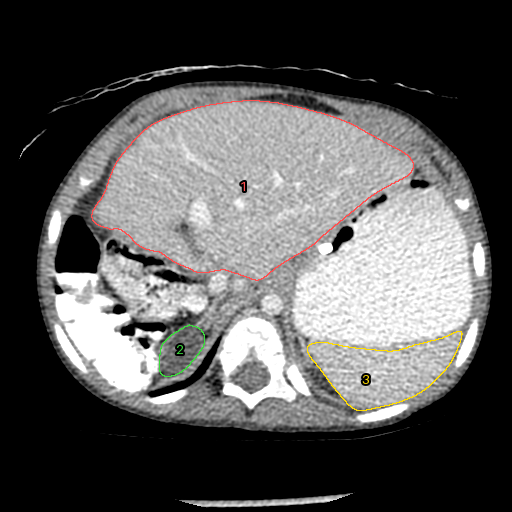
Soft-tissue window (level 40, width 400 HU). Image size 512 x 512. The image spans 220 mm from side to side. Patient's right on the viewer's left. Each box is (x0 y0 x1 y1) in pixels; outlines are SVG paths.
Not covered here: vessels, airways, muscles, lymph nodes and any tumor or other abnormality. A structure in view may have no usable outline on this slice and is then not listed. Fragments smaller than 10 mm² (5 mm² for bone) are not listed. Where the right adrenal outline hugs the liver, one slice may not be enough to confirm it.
Axial CT image, 2-year-old boy, IV and oral contrast given.
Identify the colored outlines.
1: liver
2: right kidney
3: spleen
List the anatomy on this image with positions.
Spinal canal: outline M248 360H255L263 363L270 373V380L268 384L252 393L246 391L235 380V371L237 367L242 362Z. Right lung at (191 354 211 379). The liver is at outline M242 100L278 102L339 118L407 154L413 168L407 176L369 197L314 244L258 280L224 269L193 271L158 251L139 246L120 229H109L92 220V210L106 188L116 161L144 129L192 108Z. The spleen is at outline M456 331L462 333L457 350L446 369L428 387L402 401L366 410H356L348 405L307 352V346L315 342L391 351Z. The stomach is at outline M417 176L433 180L444 190L463 223L474 275V302L468 320L459 328L437 337L393 347H362L302 337L292 323L291 300L296 277L316 244L369 199Z. The large intestine is at outline M74 210L80 211L100 234L118 231L135 246L160 254L188 270L197 277L205 296L202 310L176 321L160 344L155 380L141 394L119 391L100 377L72 343L58 317L52 287L54 253L62 225Z. Right adrenal gland at (196 301 217 332). The left adrenal gland is at outline M295 333L304 341L306 354L311 361L310 366L305 360L298 342L294 338Z. The right kidney is at outline M189 324L198 327L203 332V347L190 364L181 372L171 376L162 375L159 371V354L162 343L171 334Z. The skeleton is at (48 211 60 243); outline M56 324L61 328L81 359L86 369L85 372L82 371L72 362L62 348L57 338L55 329Z; (80 178 90 185); (147 390 185 404); outline M249 317L265 320L275 329L285 360L281 374L284 381L295 392L293 399L289 401L283 397L267 396L249 407L239 397L223 392L226 382L238 386L249 394L259 391L270 382L271 375L268 367L257 357L253 346L248 349L242 361L227 376L224 373L219 357L224 348V339L239 321Z; (287 364 309 395); (358 404 407 421); (456 320 477 366); (457 200 467 207); (472 243 484 275). Outer skin contour: outline M192 79L270 81L376 100L420 120L455 154L471 182L485 225L491 258V294L477 350L458 382L440 399L402 421L375 429L341 433L253 432L178 425L131 413L97 397L66 368L46 330L38 295L40 240L50 202L80 153L125 105L154 88Z.